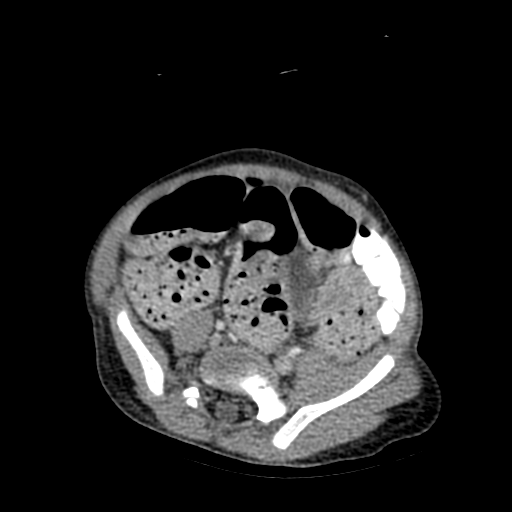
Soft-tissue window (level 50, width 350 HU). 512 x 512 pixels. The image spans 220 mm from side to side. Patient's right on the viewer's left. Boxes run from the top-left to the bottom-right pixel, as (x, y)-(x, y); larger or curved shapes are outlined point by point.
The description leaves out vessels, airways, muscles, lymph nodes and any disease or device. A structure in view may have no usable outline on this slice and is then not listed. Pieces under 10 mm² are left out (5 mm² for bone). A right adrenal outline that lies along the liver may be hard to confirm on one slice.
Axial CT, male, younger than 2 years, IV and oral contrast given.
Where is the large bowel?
Outline (211, 174) (263, 177) (286, 194) (296, 186) (309, 186) (356, 222) (351, 246) (338, 257) (310, 251) (300, 241) (288, 256) (282, 269) (293, 301) (294, 327) (290, 337) (273, 354) (256, 351) (237, 336) (226, 321) (221, 290) (208, 306) (191, 311) (163, 329) (145, 323) (128, 299) (123, 280) (126, 253) (122, 247) (130, 224) (156, 198) (188, 180) with a hole (234, 226) (238, 227) (241, 238) (222, 250) (223, 255) (233, 256) (222, 289) (219, 267) (199, 246) (201, 243) (218, 242); outline (353, 265) (363, 270) (377, 293) (379, 307) (375, 314) (379, 321) (381, 336) (379, 341) (359, 359) (343, 365) (308, 345) (304, 339) (319, 328) (318, 323) (322, 319) (339, 310) (347, 301) (353, 287) (350, 269).
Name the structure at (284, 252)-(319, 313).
Bladder.
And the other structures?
Small bowel: outline (360, 220) (383, 237) (400, 266) (405, 285) (405, 305) (398, 325) (389, 337) (383, 336) (377, 314) (381, 306) (379, 294) (363, 267) (349, 264) (347, 268) (352, 283) (345, 301) (319, 318) (314, 325) (302, 327) (297, 322) (297, 317) (311, 306) (321, 287) (321, 278) (314, 261) (304, 251) (298, 251) (298, 246) (309, 253) (340, 258) (352, 248)
Bone: outline (122, 311) (125, 312) (129, 323) (136, 335) (161, 369) (163, 377) (161, 393) (159, 394) (154, 393) (148, 386) (144, 369) (138, 354) (117, 323) (118, 315); (183, 387)-(198, 407); outline (254, 375) (257, 375) (265, 380) (265, 385) (273, 390) (276, 394) (277, 399) (285, 408) (285, 411) (282, 415) (268, 422) (264, 422) (257, 418) (259, 411) (258, 404) (252, 396) (240, 385) (240, 383) (246, 378); outline (386, 355) (389, 355) (392, 358) (393, 365) (387, 373) (370, 388) (358, 396) (315, 417) (298, 432) (285, 448) (280, 448) (274, 444) (273, 440) (275, 435) (299, 409) (304, 406) (328, 401) (351, 389)
Body surface (skin): outline (239, 150) (275, 152) (347, 178) (365, 190) (380, 208) (409, 260) (419, 288) (422, 316) (416, 348) (435, 377) (441, 393) (441, 408) (430, 427) (392, 441) (370, 455) (307, 467) (251, 463) (143, 425) (127, 415) (107, 393) (98, 374) (94, 330) (84, 289) (88, 258) (93, 247) (116, 212) (146, 187) (214, 156)